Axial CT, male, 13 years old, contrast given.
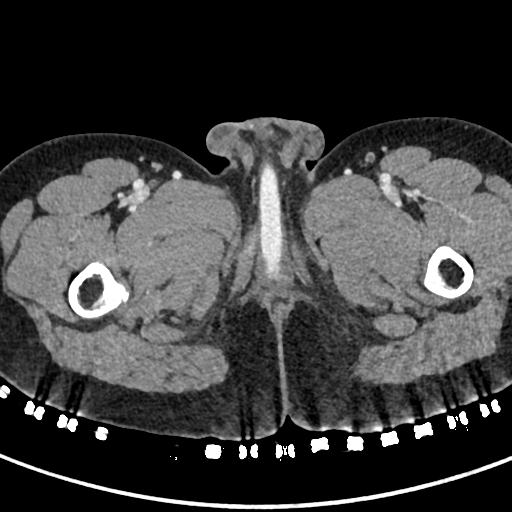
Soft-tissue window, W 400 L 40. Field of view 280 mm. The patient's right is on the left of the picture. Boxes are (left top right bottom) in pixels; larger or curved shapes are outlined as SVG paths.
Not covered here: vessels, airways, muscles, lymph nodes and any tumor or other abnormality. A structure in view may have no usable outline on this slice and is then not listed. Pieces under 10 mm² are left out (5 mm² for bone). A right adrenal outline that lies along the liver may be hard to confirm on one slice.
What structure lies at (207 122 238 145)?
Gonad (testis).
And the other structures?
Skeleton: (68 262 128 317); (424 246 473 298)
Outer skin contour: outline M260 116L306 122L331 142L375 124L420 116L465 120L510 138V388L452 405L427 417L361 432L308 430L286 417L282 425L266 437L222 440L212 436L190 438L157 434L79 417L46 405L39 399H31L11 381L1 377V166L48 140L88 132L145 136L209 162L212 157L205 147L204 138L213 125Z